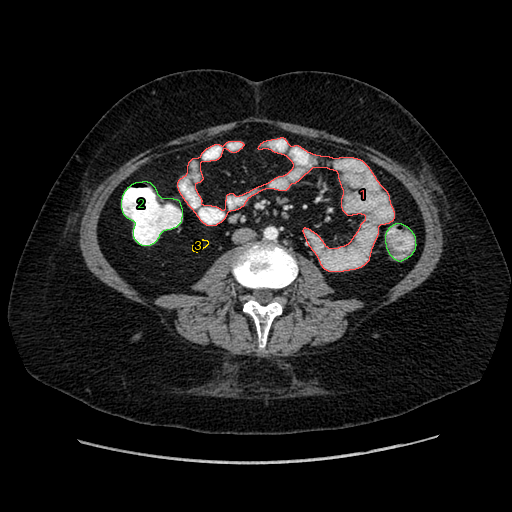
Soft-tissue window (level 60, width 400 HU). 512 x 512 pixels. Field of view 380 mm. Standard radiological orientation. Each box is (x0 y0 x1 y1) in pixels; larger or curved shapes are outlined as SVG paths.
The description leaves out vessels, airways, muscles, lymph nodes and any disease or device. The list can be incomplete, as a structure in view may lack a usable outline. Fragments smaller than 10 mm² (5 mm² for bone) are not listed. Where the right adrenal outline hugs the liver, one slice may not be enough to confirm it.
Pediatric CT, axial slice, female aged 13, IV and oral contrast given.
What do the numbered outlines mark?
1: small bowel
2: large bowel
3: right kidney
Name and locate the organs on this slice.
Large bowel at outline M142 181L150 182L162 198L179 200L182 208L181 222L176 227L164 230L157 240L150 245H141L134 239L133 228L135 223L123 214L121 208L122 195L127 187L135 182Z; outline M395 223H401L407 226L415 236L416 245L414 251L410 256L401 261L394 259L389 254L385 243L386 231L390 226Z; area 19.6 cm². The small bowel is at outline M280 137L291 146L298 145L316 155L362 160L387 191L394 218L378 227L369 260L361 267L343 271L324 269L302 231L304 227L308 228L326 246L337 248L351 240L365 219L363 214L347 215L342 210L343 190L335 170L313 167L286 190L263 189L249 197L240 208L229 211L216 225L203 223L180 194L177 182L186 174L192 158L199 157L214 144L222 146L228 141H240L244 145L238 151L224 148L218 159L200 163L203 179L195 184V188L201 203L223 210L227 194L241 195L292 168V162L285 155L257 148L263 141Z; area 48.2 cm². Right kidney at (192 239 208 252). Bone: outline M275 247L280 248L290 256L296 266V274L287 285L283 287H249L242 284L237 279L234 269L247 259L246 255L250 252L256 253L266 249L272 250Z; outline M250 300L257 302L263 307L274 302H277L281 306V313L276 315L272 319L269 329L267 331L265 344L262 347L258 343V331L254 318L248 312L243 310L244 305Z. The body surface (skin) is at outline M187 70H222L251 80L302 71L339 74L381 90L419 122L477 199L510 270V292L499 332L487 363L474 383L411 413L359 427L295 435H218L135 423L107 415L46 385L30 373L12 332L8 306L20 257L50 190L80 143L114 104L143 84Z.